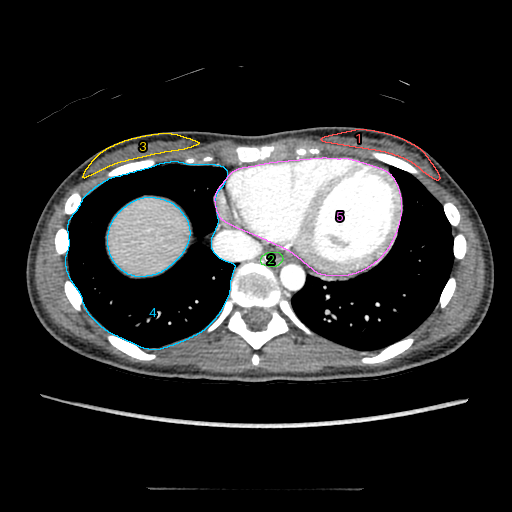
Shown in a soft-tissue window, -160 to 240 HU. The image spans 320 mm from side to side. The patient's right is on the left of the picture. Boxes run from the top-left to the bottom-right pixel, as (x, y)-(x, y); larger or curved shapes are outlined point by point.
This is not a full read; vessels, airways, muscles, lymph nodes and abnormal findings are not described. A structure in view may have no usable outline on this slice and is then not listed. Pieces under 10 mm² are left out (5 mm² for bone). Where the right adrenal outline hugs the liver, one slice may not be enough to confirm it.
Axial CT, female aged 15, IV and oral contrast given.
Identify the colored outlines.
1: left breast
2: esophagus
3: right breast
4: right lung
5: heart
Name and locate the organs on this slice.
Right lung at outline (170, 161) (215, 164) (227, 170) (225, 182) (215, 197) (218, 223) (211, 238) (211, 247) (220, 258) (235, 267) (229, 295) (219, 314) (204, 330) (173, 345) (148, 349) (108, 332) (86, 311) (66, 271) (67, 224) (82, 198) (98, 184) (114, 176) with a hole (144, 197) (163, 199) (177, 207) (188, 222) (190, 234) (182, 253) (165, 269) (151, 275) (135, 276) (114, 262) (109, 253) (107, 235) (116, 215) (131, 202). Right breast at outline (158, 133) (177, 134) (199, 143) (184, 149) (165, 151) (121, 161) (84, 178) (82, 177) (91, 161) (106, 148) (124, 140). Liver: outline (145, 196) (158, 196) (178, 205) (189, 221) (191, 238) (183, 253) (169, 267) (151, 276) (133, 277) (121, 271) (112, 260) (106, 244) (106, 233) (111, 221) (122, 208). The heart is at outline (322, 157) (348, 158) (381, 168) (391, 174) (399, 189) (401, 215) (393, 240) (377, 261) (356, 273) (317, 273) (288, 250) (225, 222) (216, 211) (215, 193) (232, 171) (269, 162). The spinal canal is at (244, 305)-(271, 328). Esophagus at (260, 252)-(283, 266). Left lung: outline (392, 168) (411, 175) (439, 203) (449, 223) (453, 259) (435, 305) (416, 327) (386, 345) (361, 349) (315, 331) (298, 316) (292, 299) (304, 287) (308, 277) (320, 280) (323, 283) (321, 287) (326, 290) (329, 283) (353, 281) (369, 272) (388, 255) (398, 237) (404, 213) (404, 197) with a hole (326, 307) (338, 317) (330, 324) (322, 320). Left breast: outline (355, 129) (384, 132) (414, 144) (425, 153) (437, 170) (440, 178) (438, 180) (432, 178) (410, 161) (391, 153) (325, 142) (320, 139) (324, 136). Bones: (55, 229)-(68, 253); outline (67, 282) (69, 282) (75, 288) (80, 296) (81, 302) (78, 308) (75, 308) (72, 305) (66, 295) (64, 286); (65, 194)-(80, 213); outline (111, 336) (114, 336) (136, 346) (143, 352) (151, 354) (153, 358) (138, 359) (128, 355) (115, 347) (110, 342) (109, 338); outline (145, 160) (151, 161) (151, 164) (147, 167) (135, 169) (118, 175) (110, 174) (113, 170) (125, 164); outline (250, 262) (260, 266) (261, 274) (251, 273) (241, 276) (237, 280) (237, 288) (242, 292) (249, 292) (260, 298) (265, 298) (271, 291) (277, 290) (279, 292) (280, 298) (288, 304) (295, 317) (306, 328) (307, 331) (299, 327) (282, 310) (278, 303) (268, 307) (259, 305) (245, 307) (235, 302) (231, 305) (230, 311) (221, 322) (215, 328) (211, 330) (210, 329) (210, 327) (221, 315) (226, 303) (232, 298) (232, 284) (238, 271) (242, 266); outline (235, 313) (239, 314) (246, 328) (252, 332) (260, 332) (265, 330) (273, 314) (275, 313) (285, 321) (287, 329) (284, 332) (270, 338) (260, 347) (254, 348) (239, 334) (229, 327) (228, 325) (230, 319); (237, 146)-(272, 161); (252, 356)-(258, 364); (298, 149)-(305, 154); outline (406, 339) (410, 339) (411, 344) (405, 350) (393, 357) (376, 363) (366, 363) (363, 360) (365, 358) (376, 356) (389, 346); outline (377, 154) (387, 154) (398, 158) (409, 164) (414, 171) (407, 171) (382, 161) (376, 156); (440, 279)-(455, 305); (444, 204)-(459, 225); (454, 235)-(465, 257). Skin surface: outline (321, 126) (378, 130) (415, 144) (453, 179) (475, 208) (491, 249) (493, 289) (480, 324) (456, 350) (406, 373) (361, 381) (225, 383) (203, 379) (154, 379) (101, 365) (63, 345) (41, 323) (30, 302) (26, 283) (32, 236) (53, 193) (91, 156) (122, 140) (158, 132) (198, 131) (259, 136).